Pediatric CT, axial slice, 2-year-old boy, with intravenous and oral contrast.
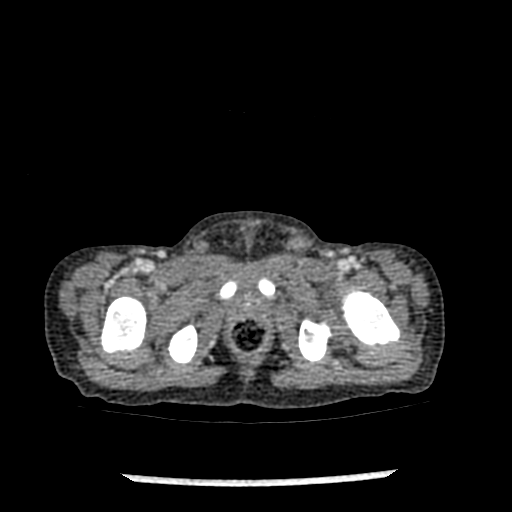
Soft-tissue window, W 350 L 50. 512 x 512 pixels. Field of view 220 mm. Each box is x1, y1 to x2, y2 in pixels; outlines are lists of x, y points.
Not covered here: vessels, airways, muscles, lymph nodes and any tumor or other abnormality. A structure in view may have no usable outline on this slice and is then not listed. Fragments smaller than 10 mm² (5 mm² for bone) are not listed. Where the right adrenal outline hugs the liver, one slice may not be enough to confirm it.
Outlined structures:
| Structure | Location |
|---|---|
| Rectum | x1=226 y1=315 x2=271 y2=358; area 2.9 cm² |
| Prostate gland | x1=236 y1=299 x2=260 y2=309 |
| Upper right femur | x1=102 y1=297 x2=145 y2=352; area 3.7 cm² |
| Upper left femur | x1=343 y1=292 x2=399 y2=343; area 3.8 cm² |
| Remaining bones | x1=168 y1=325 x2=196 y2=363; x1=220 y1=282 x2=236 y2=297; x1=259 y1=279 x2=274 y2=295; x1=298 y1=320 x2=330 y2=361 |
| Body surface (skin) | outline [238, 210, 283, 214, 337, 242, 391, 242, 412, 248, 422, 255, 437, 277, 445, 312, 443, 349, 431, 382, 413, 393, 355, 399, 291, 411, 192, 405, 128, 407, 84, 394, 56, 368, 44, 329, 44, 294, 52, 271, 63, 258, 84, 248, 106, 244, 168, 244, 205, 218] |